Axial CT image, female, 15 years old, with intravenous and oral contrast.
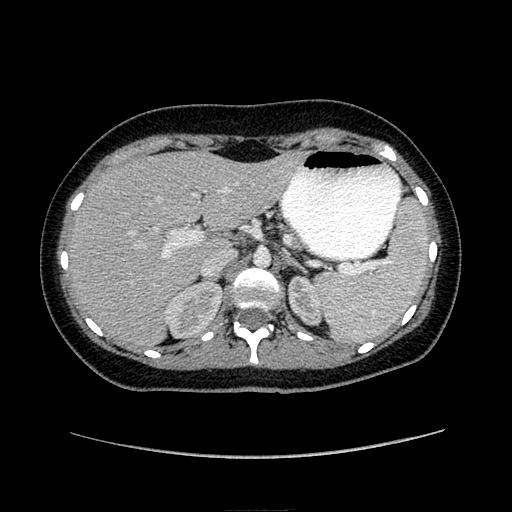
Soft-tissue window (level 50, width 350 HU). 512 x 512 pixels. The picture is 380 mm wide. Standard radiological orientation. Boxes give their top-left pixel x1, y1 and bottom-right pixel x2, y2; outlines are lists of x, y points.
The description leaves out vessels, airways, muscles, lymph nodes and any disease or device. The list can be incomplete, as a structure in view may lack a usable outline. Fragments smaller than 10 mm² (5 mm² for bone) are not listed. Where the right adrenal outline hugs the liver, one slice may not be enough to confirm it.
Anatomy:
[{"structure": "spinal canal", "location": ["outline [251, 308, 261, 310, 264, 315, 263, 323, 260, 326, 253, 329, 245, 327, 240, 320, 241, 314, 245, 310]"]},
{"structure": "liver", "location": ["outline [176, 151, 208, 152, 240, 163, 263, 162, 289, 153, 302, 155, 273, 204, 219, 233, 199, 260, 196, 277, 166, 300, 163, 306, 165, 336, 155, 345, 137, 345, 102, 327, 81, 300, 71, 267, 72, 235, 82, 206, 101, 177, 125, 164]"], "area": "138.1 cm²"},
{"structure": "spleen", "location": ["outline [407, 198, 419, 203, 427, 231, 425, 267, 417, 290, 399, 316, 378, 334, 359, 342, 338, 341, 331, 335, 314, 278, 325, 272, 360, 275, 381, 267, 387, 259, 398, 207]"], "area": "44.3 cm²"},
{"structure": "stomach", "location": ["outline [338, 145, 358, 146, 378, 153, 394, 168, 402, 183, 387, 238, 376, 253, 365, 259, 329, 261, 315, 255, 300, 241, 278, 209, 280, 197, 306, 155, 316, 148]"], "area": "60.5 cm²"},
{"structure": "right kidney", "location": ["outline [209, 281, 215, 282, 221, 288, 221, 300, 217, 311, 210, 322, 196, 334, 189, 337, 176, 338, 171, 333, 166, 318, 169, 302, 183, 289, 193, 284]"], "area": "12.7 cm²"},
{"structure": "left kidney", "location": ["outline [294, 276, 301, 276, 306, 278, 312, 284, 315, 290, 321, 311, 321, 320, 316, 325, 310, 325, 304, 322, 291, 307, 288, 295, 288, 287, 290, 281]"], "area": "6.6 cm²"},
{"structure": "bones", "location": ["x1=60 y1=252 x2=67 y2=267", "x1=71 y1=194 x2=83 y2=209", "x1=86 y1=319 x2=101 y2=334", "x1=145 y1=350 x2=158 y2=357", "x1=202 y1=332 x2=212 y2=339", "outline [236, 322, 241, 327, 247, 329, 252, 333, 260, 328, 265, 328, 268, 331, 267, 335, 263, 337, 257, 344, 255, 350, 257, 361, 255, 363, 250, 360, 252, 352, 249, 344, 244, 338, 238, 335, 234, 329, 234, 324]", "outline [249, 269, 258, 269, 270, 273, 274, 277, 277, 283, 277, 287, 273, 287, 262, 280, 255, 280, 251, 283, 241, 282, 237, 284, 235, 282, 238, 275, 243, 271]", "x1=298 y1=332 x2=310 y2=339", "x1=359 y1=342 x2=372 y2=352", "x1=381 y1=147 x2=395 y2=159", "x1=402 y1=306 x2=415 y2=323", "x1=416 y1=188 x2=427 y2=204", "x1=429 y1=243 x2=436 y2=259"]},
{"structure": "skin surface", "location": ["outline [314, 98, 359, 106, 396, 126, 429, 162, 449, 196, 459, 230, 461, 269, 451, 313, 432, 348, 413, 363, 367, 379, 296, 393, 136, 391, 115, 385, 93, 371, 56, 328, 40, 279, 40, 244, 46, 213, 58, 186, 76, 161, 107, 131, 149, 110, 182, 104, 266, 104]"]}]